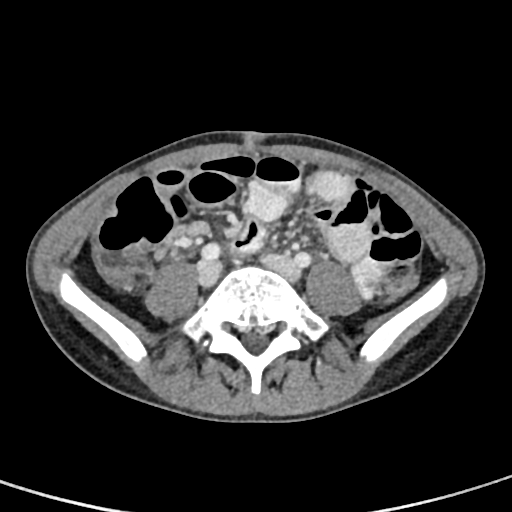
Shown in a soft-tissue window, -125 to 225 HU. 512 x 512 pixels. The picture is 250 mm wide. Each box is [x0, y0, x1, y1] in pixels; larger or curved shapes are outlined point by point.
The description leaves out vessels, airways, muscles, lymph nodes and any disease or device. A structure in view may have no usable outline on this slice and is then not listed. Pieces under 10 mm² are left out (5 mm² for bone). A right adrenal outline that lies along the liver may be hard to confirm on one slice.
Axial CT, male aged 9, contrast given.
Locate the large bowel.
Outline 142,174 151,178 161,196 179,193 190,214 179,220 164,240 147,254 146,269 137,283 110,286 96,267 91,236 113,197; outline 399,261 410,261 414,264 418,273 418,282 416,286 389,303 375,303 374,297 383,294 382,291 379,291 376,288 382,277 386,270 392,264.
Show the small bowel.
Outline 228,155 253,158 284,156 295,162 303,175 311,170 327,169 350,172 369,180 395,199 414,220 421,234 419,256 391,261 377,281 371,299 365,301 353,277 329,250 310,216 311,210 326,207 326,201 319,195 299,192 283,214 268,227 264,247 249,257 234,258 228,246 242,229 240,209 249,197 245,178 239,179 238,189 229,201 209,209 196,207 185,186 163,195 154,182 154,173 160,168.
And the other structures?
Bone: outline 64,274 66,274 96,305 131,331 143,346 145,355 138,361 129,357 99,324 81,310 68,303 62,297 60,290; outline 248,267 272,272 284,279 327,326 316,339 294,326 290,334 299,342 299,347 281,353 263,368 258,393 251,390 251,374 240,360 227,352 210,350 213,336 209,331 205,329 195,339 184,328 230,273 with a hole 225,320 239,326 254,327 284,320 288,327 255,357 220,328; outline 441,279 445,282 446,291 440,303 410,323 378,357 374,360 368,360 361,351 364,344 373,333 418,300
Body surface (skin): outline 225,130 307,134 360,150 415,182 470,229 484,259 481,292 462,333 434,366 390,393 328,415 284,423 241,423 190,417 126,397 91,378 59,349 38,317 26,278 28,250 42,224 83,190 140,156 182,138